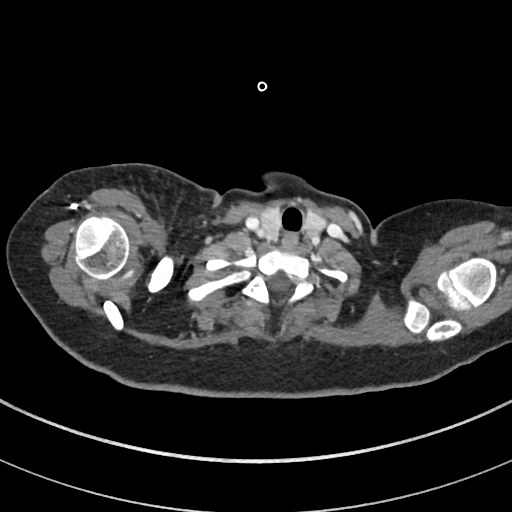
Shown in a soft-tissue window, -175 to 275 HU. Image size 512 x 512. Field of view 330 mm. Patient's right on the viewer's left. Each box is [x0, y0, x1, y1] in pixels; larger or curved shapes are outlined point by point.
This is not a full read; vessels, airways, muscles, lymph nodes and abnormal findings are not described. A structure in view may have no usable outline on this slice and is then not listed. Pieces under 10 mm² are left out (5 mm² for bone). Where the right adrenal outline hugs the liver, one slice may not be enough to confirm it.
Pediatric CT, axial slice, male aged 13, contrast given.
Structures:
| Organ or tissue | Where |
|---|---|
| Spinal canal | [268, 276, 289, 296] |
| Esophagus | [281, 233, 298, 247] |
| Skeleton | outline 91,217 109,218 123,229 127,238 127,256 123,265 109,277 102,279 91,275 76,260 76,235 78,229 84,221; outline 108,300 115,305 121,316 123,325 120,329 116,328 112,324 104,311 103,305; [148, 257, 172, 292]; outline 244,271 247,271 249,273 247,278 218,287 199,300 193,300 189,296 189,292 193,288; [206, 259, 229, 270]; [235, 249, 255, 266]; [243, 276, 268, 302]; [258, 250, 308, 279]; [291, 282, 312, 300]; [321, 269, 347, 281]; [404, 301, 428, 332]; [427, 320, 460, 339]; [437, 258, 495, 308] |
| Outer skin contour | outline 123,163 159,166 215,190 252,187 274,174 289,174 349,200 375,221 442,199 467,199 510,206 511,341 435,381 354,395 297,399 224,398 124,385 84,365 52,339 17,291 6,257 7,241 13,226 28,206 55,181 81,168 |